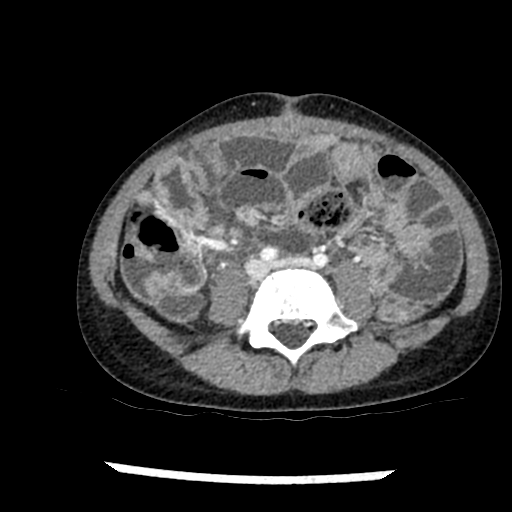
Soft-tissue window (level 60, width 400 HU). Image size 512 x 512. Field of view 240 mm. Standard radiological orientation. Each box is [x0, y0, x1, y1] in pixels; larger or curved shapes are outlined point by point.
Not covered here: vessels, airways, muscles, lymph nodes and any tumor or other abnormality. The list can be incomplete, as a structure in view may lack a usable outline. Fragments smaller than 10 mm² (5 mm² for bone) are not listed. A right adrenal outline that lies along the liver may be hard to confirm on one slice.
Pediatric CT, axial slice, male aged 6, IV contrast given.
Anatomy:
| Structure | Location |
|---|---|
| Large bowel | outline 149,211 172,225 206,269 206,280 200,291 207,298 207,303 193,321 170,321 151,305 138,301 122,279 119,258 124,234; [291, 186, 357, 235]; [374, 294, 426, 324] |
| Small bowel | outline 266,130 325,133 373,142 402,155 430,178 449,202 461,237 461,269 449,294 434,306 391,292 386,292 375,302 368,270 342,239 358,213 357,203 344,187 333,184 324,185 298,199 291,207 289,217 292,225 302,232 321,237 305,255 282,254 268,244 256,257 246,258 241,265 211,268 175,226 153,209 144,212 131,227 126,227 131,200 166,160 212,138 |
| Bone | outline 290,269 304,269 318,274 331,290 340,312 354,321 357,327 333,342 313,344 294,363 273,347 252,346 249,342 250,331 239,331 262,283 269,276 with a hole 280,317 310,318 318,326 299,348 291,350 267,330 267,325 |
| Body surface (skin) | outline 257,92 330,94 365,106 427,144 471,189 489,220 497,243 501,302 488,346 478,360 456,379 418,396 374,406 333,411 250,413 183,406 153,399 116,380 93,356 78,320 76,284 84,237 100,202 121,173 164,135 215,104 |